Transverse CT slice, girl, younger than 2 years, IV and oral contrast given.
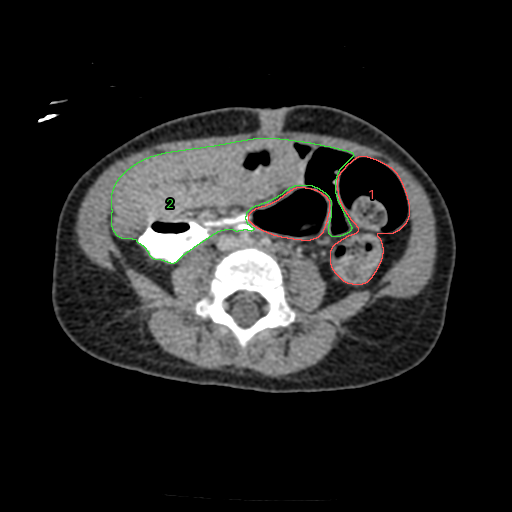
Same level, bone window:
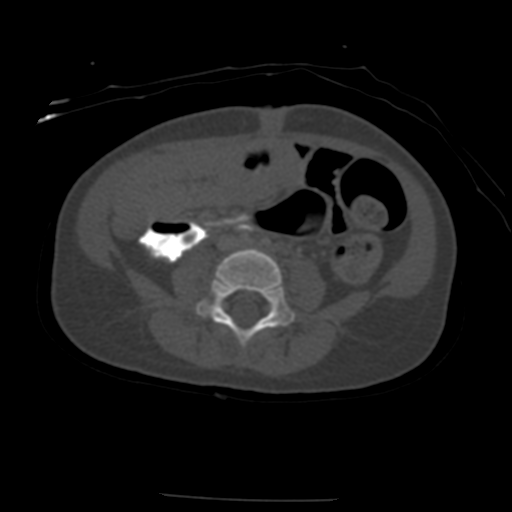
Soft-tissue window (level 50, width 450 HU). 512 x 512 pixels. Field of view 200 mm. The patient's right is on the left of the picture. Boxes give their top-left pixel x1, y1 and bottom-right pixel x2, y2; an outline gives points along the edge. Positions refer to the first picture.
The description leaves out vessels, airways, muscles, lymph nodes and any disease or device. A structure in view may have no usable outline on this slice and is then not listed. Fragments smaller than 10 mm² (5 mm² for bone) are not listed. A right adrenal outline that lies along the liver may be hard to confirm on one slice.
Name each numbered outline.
1: large intestine
2: small intestine
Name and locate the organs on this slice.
Small intestine: outline [253, 138, 303, 141, 352, 152, 354, 155, 339, 170, 335, 180, 337, 199, 351, 230, 340, 236, 331, 236, 328, 233, 331, 216, 329, 197, 311, 185, 295, 185, 246, 213, 246, 221, 253, 230, 218, 231, 174, 263, 154, 259, 135, 239, 115, 234, 111, 226, 111, 193, 118, 178, 131, 166, 165, 152]; 27.7 cm². Large intestine: outline [296, 187, 317, 190, 329, 200, 327, 221, 323, 232, 318, 237, 310, 240, 281, 237, 257, 228, 248, 220, 248, 215, 252, 210, 277, 200]; outline [358, 156, 376, 159, 397, 173, 407, 195, 409, 216, 399, 230, 377, 234, 383, 247, 381, 261, 367, 282, 352, 284, 343, 281, 332, 269, 330, 250, 335, 243, 358, 230, 344, 210, 337, 190, 338, 175]; 14.8 cm². Bones at outline [247, 248, 263, 252, 277, 264, 285, 303, 294, 313, 294, 318, 286, 325, 267, 327, 256, 332, 242, 345, 229, 327, 215, 322, 209, 315, 198, 314, 196, 305, 202, 300, 209, 304, 214, 301, 211, 283, 215, 278, 217, 266, 233, 252] with a hole [237, 289, 258, 291, 270, 303, 268, 313, 245, 330, 239, 328, 222, 307, 222, 300]. Skin surface at outline [287, 105, 336, 108, 372, 124, 414, 159, 441, 194, 453, 227, 455, 262, 445, 318, 429, 353, 409, 370, 362, 387, 318, 392, 262, 392, 194, 384, 133, 371, 102, 361, 76, 345, 56, 317, 51, 283, 60, 213, 81, 176, 124, 142, 169, 120, 219, 108].